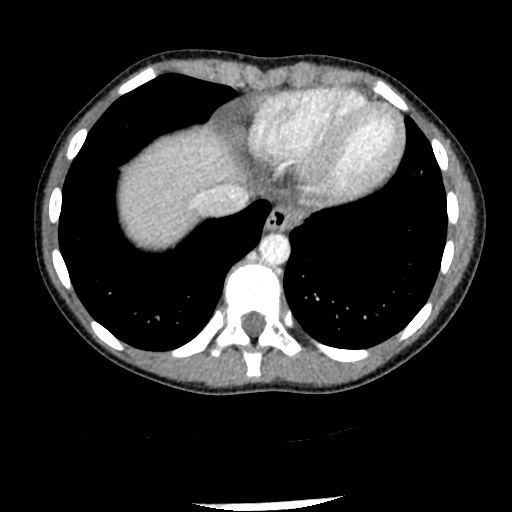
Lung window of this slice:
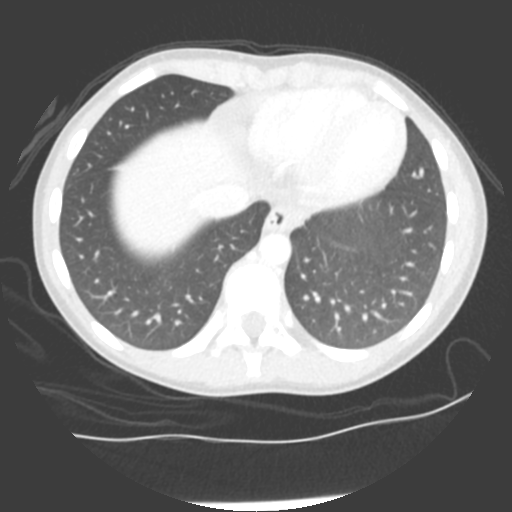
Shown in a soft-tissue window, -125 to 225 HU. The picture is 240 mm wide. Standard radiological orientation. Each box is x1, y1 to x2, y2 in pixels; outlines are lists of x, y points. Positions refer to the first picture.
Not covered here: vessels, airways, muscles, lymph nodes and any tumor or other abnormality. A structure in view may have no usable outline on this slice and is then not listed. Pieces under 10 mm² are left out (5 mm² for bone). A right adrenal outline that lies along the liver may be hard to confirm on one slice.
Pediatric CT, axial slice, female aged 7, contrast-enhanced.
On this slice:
Spinal canal: x1=240 y1=311 x2=266 y2=335. The right lung is at outline [165, 74, 180, 74, 220, 84, 230, 88, 233, 96, 220, 103, 202, 121, 184, 123, 156, 134, 113, 168, 113, 219, 121, 239, 140, 256, 160, 258, 174, 252, 212, 220, 239, 214, 259, 201, 265, 202, 269, 211, 263, 220, 259, 240, 226, 271, 217, 302, 203, 326, 188, 341, 176, 347, 143, 349, 117, 337, 92, 315, 78, 296, 60, 249, 60, 214, 66, 177, 94, 125, 119, 98]. The left lung is at outline [407, 119, 413, 121, 429, 143, 445, 195, 445, 240, 437, 274, 423, 304, 396, 332, 366, 347, 329, 345, 303, 327, 288, 302, 284, 273, 292, 255, 290, 233, 313, 215, 360, 204, 383, 190, 402, 163, 406, 151]. Heart at outline [324, 85, 358, 86, 384, 98, 402, 114, 405, 141, 397, 167, 380, 187, 346, 203, 308, 213, 275, 199, 224, 141, 210, 117, 220, 106, 252, 92]. Esophagus: x1=263 y1=206 x2=303 y2=232. Liver: outline [203, 123, 209, 124, 252, 176, 256, 183, 255, 195, 237, 211, 204, 220, 162, 253, 142, 251, 127, 239, 120, 226, 116, 208, 118, 175, 136, 153, 156, 138, 172, 130]. The bones are at x1=49 y1=188 x2=61 y2=222; x1=52 y1=250 x2=69 y2=287; x1=67 y1=129 x2=86 y2=158; x1=92 y1=322 x2=122 y2=349; x1=119 y1=68 x2=154 y2=93; outline [217, 311, 222, 315, 222, 325, 211, 337, 205, 347, 201, 351, 188, 356, 175, 356, 173, 352, 195, 338, 206, 327]; x1=212 y1=350 x2=219 y2=356; outline [248, 264, 265, 266, 277, 278, 278, 321, 300, 348, 292, 355, 275, 346, 260, 344, 259, 337, 266, 326, 266, 317, 255, 310, 240, 316, 240, 325, 249, 339, 246, 344, 229, 343, 220, 346, 217, 341, 227, 326, 228, 280, 237, 269]; x1=244 y1=352 x2=260 y2=376; x1=285 y1=312 x2=291 y2=325; outline [319, 345, 346, 350, 363, 350, 367, 354, 361, 359, 344, 362, 330, 357, 319, 347]; x1=374 y1=81 x2=406 y2=109; x1=401 y1=304 x2=431 y2=339; x1=432 y1=139 x2=448 y2=169; x1=441 y1=241 x2=454 y2=272; x1=447 y1=192 x2=458 y2=223. Skin surface: outline [182, 49, 222, 50, 258, 56, 320, 54, 362, 62, 382, 70, 406, 86, 458, 141, 475, 171, 483, 195, 485, 233, 481, 255, 471, 283, 452, 317, 429, 343, 405, 362, 363, 385, 332, 393, 264, 391, 201, 394, 159, 383, 118, 365, 93, 347, 64, 316, 44, 282, 36, 254, 34, 208, 45, 165, 68, 124, 116, 77, 145, 58].